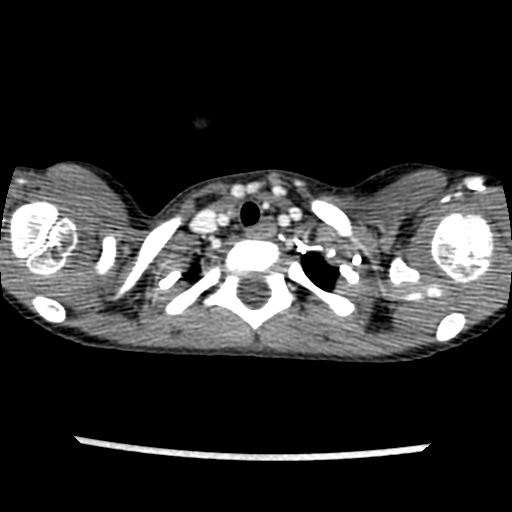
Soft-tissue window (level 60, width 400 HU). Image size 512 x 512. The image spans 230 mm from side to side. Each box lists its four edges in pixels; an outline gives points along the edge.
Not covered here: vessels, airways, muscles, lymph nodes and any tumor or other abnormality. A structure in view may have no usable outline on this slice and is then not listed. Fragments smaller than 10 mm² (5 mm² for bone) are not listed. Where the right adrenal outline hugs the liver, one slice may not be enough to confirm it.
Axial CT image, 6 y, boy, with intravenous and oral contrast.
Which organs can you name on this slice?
Spinal canal, right lung, left lung and esophagus.
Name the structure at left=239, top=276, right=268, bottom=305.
Spinal canal.
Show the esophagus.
At left=246, top=223, right=276, bottom=239.
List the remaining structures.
Right lung: left=185, top=265, right=198, bottom=281
Left lung: left=301, top=252, right=338, bottom=290; 1.9 cm²
Bones: outline (35, 202) (45, 202) (54, 206) (57, 211) (56, 222) (66, 218) (81, 228) (76, 244) (77, 254) (66, 258) (63, 265) (47, 275) (32, 271) (26, 264) (28, 258) (18, 257) (12, 249) (10, 227) (13, 214) (22, 206); left=33, top=296, right=64, bottom=321; left=96, top=236, right=115, bottom=273; outline (178, 217) (180, 219) (180, 223) (167, 241) (143, 270) (135, 282) (128, 289) (120, 293) (120, 289) (132, 271) (137, 261) (141, 247) (147, 236) (157, 227); left=159, top=270, right=180, bottom=290; outline (216, 267) (219, 269) (219, 277) (214, 284) (203, 290) (181, 313) (169, 314) (166, 311) (167, 305) (175, 297) (188, 290) (197, 283) (207, 272); outline (244, 240) (270, 242) (277, 247) (279, 253) (277, 260) (266, 270) (249, 270) (237, 275) (237, 298) (251, 310) (263, 307) (271, 297) (271, 288) (265, 277) (272, 272) (283, 275) (287, 290) (292, 296) (288, 307) (275, 313) (256, 328) (230, 309) (217, 304) (207, 305) (205, 303) (205, 300) (220, 288) (226, 278) (234, 274) (227, 268) (226, 259) (235, 244); outline (292, 262) (297, 262) (299, 264) (303, 273) (316, 287) (324, 292) (336, 294) (345, 298) (353, 305) (353, 310) (345, 316) (338, 315) (325, 301) (313, 291) (292, 279) (288, 274) (288, 269) (291, 265) (289, 263); outline (316, 200) (324, 201) (339, 209) (349, 221) (351, 234) (341, 235) (334, 227) (320, 218) (312, 209) (312, 203); left=340, top=264, right=358, bottom=284; left=390, top=258, right=419, bottom=285; left=404, top=292, right=422, bottom=300; left=428, top=288, right=440, bottom=295; outline (452, 214) (460, 214) (463, 217) (479, 216) (485, 221) (491, 233) (491, 253) (484, 258) (489, 263) (487, 269) (475, 279) (464, 282) (457, 281) (449, 275) (433, 258) (431, 251) (435, 231) (442, 220); left=436, top=313, right=465, bottom=340
Skin surface: outline (67, 161) (85, 162) (103, 169) (148, 208) (161, 206) (201, 181) (256, 170) (285, 170) (335, 184) (352, 183) (385, 168) (406, 163) (479, 172) (499, 185) (510, 207) (510, 303) (500, 318) (480, 335) (434, 355) (403, 362) (348, 363) (156, 354) (75, 343) (44, 329) (18, 312) (1, 295) (0, 282) (0, 229) (4, 211) (1, 207) (12, 181) (26, 168)